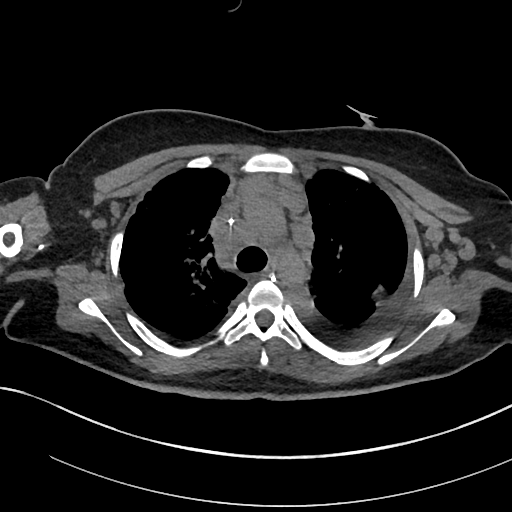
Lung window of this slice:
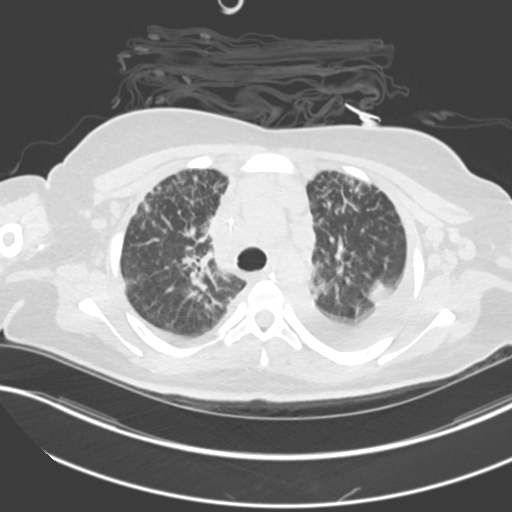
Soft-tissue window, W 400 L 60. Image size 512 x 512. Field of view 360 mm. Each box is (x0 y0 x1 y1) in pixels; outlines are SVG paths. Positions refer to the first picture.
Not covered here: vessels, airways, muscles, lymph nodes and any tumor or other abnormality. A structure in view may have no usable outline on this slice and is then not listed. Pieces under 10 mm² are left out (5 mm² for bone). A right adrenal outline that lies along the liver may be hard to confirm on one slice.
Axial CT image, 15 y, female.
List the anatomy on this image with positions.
| Organ or tissue | Where |
|---|---|
| Spinal canal | (255 309 273 326) |
| Right lung | outline M186 168H214L227 177L228 183L205 235L198 240L202 242L208 236L212 250L198 261L192 257L184 261L194 262L200 268V275L203 272L208 275V263L213 259L223 273L234 274L245 282L244 287L229 300L226 312L213 328L190 339L163 331L143 319L126 298V284L120 272L124 234L138 205L161 180Z with a hole M193 271L206 287L203 290L191 281Z; 69.0 cm² |
| Left lung | outline M321 170H336L374 184L393 203L405 230L407 255L400 281L394 289L378 283L370 295L373 311L355 325L328 318L316 306V295L311 292L312 251L316 236L306 183Z; 57.4 cm² |
| Thymus | outline M249 175H264L277 186L291 190L298 194L304 202L303 210L300 212L290 211L275 200L266 196H254L248 198L241 197L236 191L235 187L242 178Z; 6.6 cm² |
| Esophagus | (266 267 283 284); 1.2 cm² |
| Bones | (0 223 22 257); outline M86 298H89L97 306L104 317L113 326L115 331L123 340L137 348L141 352L140 355L129 348L101 318L86 313L80 309L79 303Z; (110 234 122 274); outline M261 281H269L275 285L282 295L281 308L289 305L299 322L313 337L337 352L360 351L387 338L391 340L383 351L367 361L352 365L341 364L312 348L284 317L282 319L296 336L299 348L277 335L262 340L248 332L230 344H227L223 337L188 355L175 356L144 341L128 320V315L134 317L157 338L173 348L187 350L201 346L218 338V330L241 303L247 308L250 305L248 296L252 288Z with a hole M263 309L274 315V321L264 332L254 318Z; (188 157 210 166); (244 154 292 172); (261 352 267 364); (345 167 367 179); outline M443 309H447L453 314L454 319L452 322L448 324L435 325L429 328L413 344L396 356L383 363L378 362V360L382 356L399 351L408 345L414 338L419 335L420 332H422L429 326Z; (414 250 423 295) |
| Skin surface | outline M156 108L204 112L271 131L322 126L375 127L419 132L440 142L473 175L510 196V344L460 371L437 379L345 397L271 401L202 399L154 391L127 383L53 351L22 343L3 333L1 331L4 330L0 329V183L24 176H45L103 124L125 114Z |